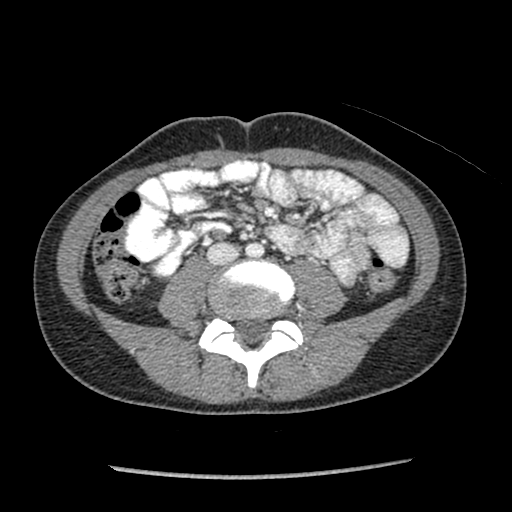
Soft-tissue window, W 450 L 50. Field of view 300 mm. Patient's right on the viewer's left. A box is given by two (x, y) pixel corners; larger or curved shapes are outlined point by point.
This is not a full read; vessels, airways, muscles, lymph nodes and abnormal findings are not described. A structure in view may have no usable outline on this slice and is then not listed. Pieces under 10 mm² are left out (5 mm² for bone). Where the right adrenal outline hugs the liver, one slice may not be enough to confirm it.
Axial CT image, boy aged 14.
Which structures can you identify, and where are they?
| Label | Position |
|---|---|
| Large intestine | outline (128, 191) (136, 192) (141, 204) (125, 224) (123, 247) (141, 262) (142, 269) (129, 298) (126, 302) (117, 305) (111, 303) (102, 291) (93, 265) (92, 245) (102, 216) (118, 198); (364, 249)-(397, 297) |
| Small intestine | outline (238, 159) (259, 160) (274, 169) (332, 169) (357, 181) (367, 191) (382, 195) (395, 209) (399, 222) (407, 231) (409, 251) (406, 263) (395, 266) (370, 248) (361, 275) (353, 286) (347, 287) (322, 259) (285, 253) (268, 237) (265, 226) (289, 224) (307, 231) (320, 230) (330, 214) (312, 197) (300, 197) (291, 207) (259, 197) (255, 194) (256, 180) (246, 185) (230, 181) (201, 187) (199, 189) (209, 201) (209, 207) (186, 215) (167, 215) (165, 226) (169, 230) (184, 229) (204, 219) (226, 222) (233, 228) (226, 234) (216, 230) (204, 234) (188, 249) (173, 273) (164, 273) (128, 249) (126, 231) (143, 204) (136, 190) (142, 182) (178, 169) (217, 170) |
| Skeleton | outline (215, 319) (227, 322) (234, 329) (232, 340) (237, 342) (245, 352) (259, 351) (271, 338) (271, 333) (274, 331) (272, 326) (278, 321) (289, 321) (295, 324) (299, 328) (303, 340) (294, 349) (282, 351) (266, 360) (259, 369) (255, 386) (250, 387) (248, 385) (248, 372) (242, 363) (225, 354) (209, 352) (199, 344) (208, 324); outline (252, 261) (264, 261) (275, 264) (286, 272) (291, 278) (295, 288) (292, 296) (287, 300) (282, 300) (280, 299) (278, 293) (275, 291) (271, 293) (269, 289) (263, 286) (257, 286) (253, 283) (244, 283) (232, 279) (232, 272) (247, 271) (250, 268) |
| Outer skin contour | outline (275, 112) (309, 114) (339, 126) (408, 170) (442, 202) (457, 229) (466, 272) (463, 314) (445, 352) (424, 373) (401, 387) (358, 401) (297, 413) (184, 413) (118, 401) (80, 383) (61, 366) (48, 348) (34, 304) (36, 249) (52, 215) (86, 181) (171, 122) (197, 116) (250, 119) |